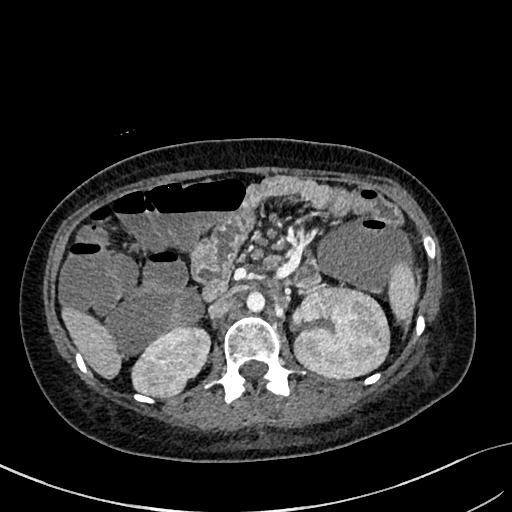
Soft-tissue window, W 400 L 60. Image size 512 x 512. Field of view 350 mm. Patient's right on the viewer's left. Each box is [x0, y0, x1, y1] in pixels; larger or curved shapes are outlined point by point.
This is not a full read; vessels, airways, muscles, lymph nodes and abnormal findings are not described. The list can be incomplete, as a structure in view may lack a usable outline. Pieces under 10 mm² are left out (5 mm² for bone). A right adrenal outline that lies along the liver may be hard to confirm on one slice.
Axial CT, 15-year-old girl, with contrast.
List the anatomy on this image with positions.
[{"structure": "large intestine", "location": ["outline 230,177 246,184 242,204 223,224 209,230 192,249 180,254 187,270 186,283 196,291 205,306 199,324 169,329 156,336 141,352 128,357 119,351 112,332 91,308 84,311 59,304 60,270 78,230 96,208 128,192 165,182 191,183", "outline 358,216 376,218 398,226 413,248 413,268 398,257 389,270 385,289 379,294 364,291 331,277 323,272 317,262 316,251 324,236"], "area": "about 115.5 cm² on this slice"},
{"structure": "liver", "location": ["outline 62,308 79,310 99,321 109,330 120,358 120,367 114,377 110,379 103,377 88,363 75,344 62,318"], "area": "about 10.9 cm² on this slice"},
{"structure": "right kidney", "location": ["outline 179,328 200,328 208,333 209,348 202,367 177,393 158,397 137,391 131,379 134,364 156,338"], "area": "about 18.2 cm² on this slice"},
{"structure": "small intestine", "location": ["outline 280,174 315,179 337,188 374,188 400,207 404,215 403,224 359,213 333,218 327,208 319,209 296,194 267,198 235,256 227,290 206,303 201,295 202,285 190,274 188,255 208,233 226,224 237,213 251,183", "outline 309,257 311,257 315,261 321,272 321,281 319,285 310,289 304,289 292,285 291,282 295,272 302,263"], "area": "about 37.3 cm² on this slice"},
{"structure": "spinal canal", "location": ["outline 249,360 259,360 265,363 267,365 267,370 265,373 254,380 248,379 241,375 238,372 238,367"]},
{"structure": "left kidney", "location": ["outline 326,288 355,290 371,298 381,308 389,333 389,346 383,360 372,370 354,377 335,379 308,369 297,359 294,341 300,333 317,328 336,330 334,324 326,319 299,324 292,321 294,311 303,298"], "area": "about 32.3 cm² on this slice"},
{"structure": "spleen", "location": ["outline 397,260 403,260 405,262 413,275 415,283 415,300 413,311 409,323 406,326 402,325 395,317 388,296 388,280 390,272"], "area": "about 6.6 cm² on this slice"},
{"structure": "skeleton", "location": ["[76, 355, 85, 370]", "[135, 394, 151, 402]", "outline 243,318 257,318 273,328 279,342 278,361 288,371 289,391 286,395 274,393 267,387 268,380 265,376 268,371 267,364 250,358 238,368 238,373 243,379 241,394 229,402 226,400 226,393 220,382 228,368 224,349 226,334 235,323", "[365, 374, 378, 383]", "[416, 318, 423, 333]", "[424, 237, 435, 256]"]},
{"structure": "outer skin contour", "location": ["outline 231,138 290,138 360,148 397,164 429,190 447,214 459,238 469,268 475,303 473,354 467,371 454,389 404,423 372,437 315,455 263,461 196,463 134,455 91,439 62,418 34,376 20,327 22,275 43,223 74,189 120,160 173,144"]}]